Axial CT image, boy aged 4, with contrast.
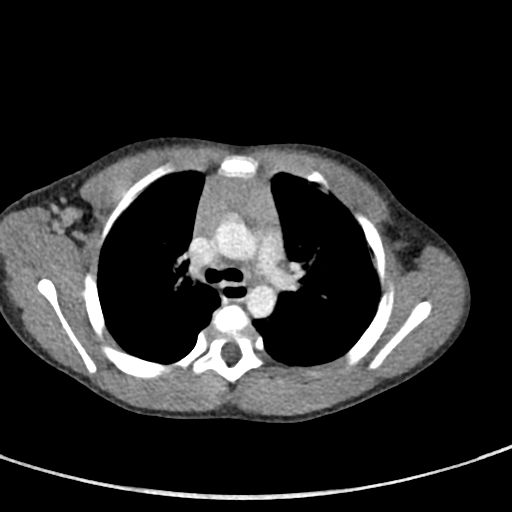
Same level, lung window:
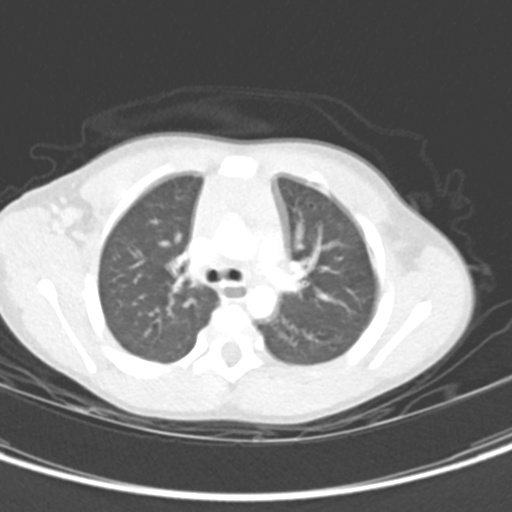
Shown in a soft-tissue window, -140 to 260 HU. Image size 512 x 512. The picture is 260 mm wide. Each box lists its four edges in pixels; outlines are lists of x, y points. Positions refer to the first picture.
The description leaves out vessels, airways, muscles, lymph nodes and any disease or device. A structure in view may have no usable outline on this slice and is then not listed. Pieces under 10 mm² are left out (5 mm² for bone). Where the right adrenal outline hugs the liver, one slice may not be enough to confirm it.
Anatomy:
Vertebral canal: left=220, top=342, right=241, bottom=363. Right lung at outline (185, 173) (200, 176) (203, 182) (193, 213) (189, 241) (169, 263) (176, 277) (171, 288) (177, 292) (188, 279) (192, 287) (202, 285) (214, 290) (219, 300) (207, 324) (197, 333) (191, 349) (175, 361) (162, 363) (135, 355) (116, 340) (102, 310) (98, 271) (106, 239) (130, 206) (161, 181); left=179, top=266, right=185, bottom=273. Left lung: outline (281, 176) (293, 178) (333, 198) (345, 210) (363, 238) (377, 280) (377, 296) (369, 322) (348, 349) (328, 361) (307, 365) (282, 361) (267, 349) (257, 326) (276, 316) (283, 295) (299, 293) (308, 285) (306, 278) (322, 248) (318, 239) (309, 257) (299, 260) (291, 257) (286, 211) (277, 184) with a hole (298, 226) (302, 229) (300, 243) (303, 246) (299, 249) (295, 247). The thymus is at outline (210, 173) (233, 180) (262, 177) (271, 193) (277, 223) (270, 229) (260, 231) (234, 210) (226, 213) (220, 219) (211, 234) (194, 233) (198, 206) (206, 177). Esophagus at outline (228, 283) (243, 283) (248, 289) (247, 297) (244, 300) (238, 302) (225, 300) (219, 292) (219, 287) (223, 284). The bone is at outline (42, 279) (48, 279) (53, 284) (56, 291) (56, 298) (59, 310) (76, 339) (94, 364) (95, 370) (93, 372) (91, 372) (86, 366) (82, 356) (64, 329) (53, 306) (37, 288) (38, 283); outline (87, 276) (89, 276) (95, 283) (97, 298) (103, 320) (103, 325) (100, 334) (94, 329) (90, 321) (86, 308) (86, 301) (83, 295) (83, 292) (86, 289) (85, 280); outline (159, 168) (169, 170) (159, 175) (138, 190) (127, 205) (116, 216) (104, 235) (104, 229) (106, 224) (110, 216) (121, 201) (124, 194) (140, 180); outline (106, 347) (147, 362) (158, 364) (164, 367) (165, 369) (153, 377) (139, 377) (128, 374) (121, 370) (107, 356) (104, 351) (104, 348); outline (200, 333) (203, 333) (205, 338) (205, 349) (187, 365) (179, 365) (177, 363) (188, 355) (195, 347); outline (231, 305) (239, 307) (247, 318) (247, 324) (237, 332) (250, 341) (251, 349) (261, 363) (257, 367) (248, 369) (232, 381) (213, 369) (207, 369) (198, 373) (195, 372) (194, 363) (210, 350) (211, 343) (216, 339) (225, 339) (220, 348) (220, 357) (228, 368) (232, 368) (241, 359) (242, 351) (236, 339) (231, 334) (219, 330) (213, 322) (216, 312) (225, 306); outline (234, 157) (241, 157) (248, 161) (250, 160) (253, 164) (255, 163) (256, 165) (254, 170) (252, 172) (247, 172) (243, 176) (227, 175) (225, 171) (222, 169) (222, 164) (225, 160); left=308, top=172, right=324, bottom=182; outline (390, 292) (393, 293) (392, 304) (385, 327) (374, 344) (366, 353) (355, 362) (350, 363) (349, 352) (373, 321) (378, 311) (382, 298) (385, 295) (388, 295); outline (359, 217) (365, 218) (374, 227) (379, 236) (384, 254) (383, 277) (380, 274) (378, 268) (376, 255) (368, 242) (364, 228) (358, 218); outline (422, 302) (427, 302) (430, 305) (430, 310) (427, 316) (410, 330) (391, 349) (376, 367) (370, 367) (370, 365) (380, 351) (404, 325) (415, 307). Body surface (skin) at outline (158, 136) (190, 136) (239, 145) (316, 144) (359, 160) (439, 233) (461, 260) (471, 290) (470, 310) (461, 333) (438, 359) (402, 383) (340, 411) (292, 423) (143, 415) (108, 401) (53, 367) (30, 350) (1, 321) (1, 208) (120, 146).